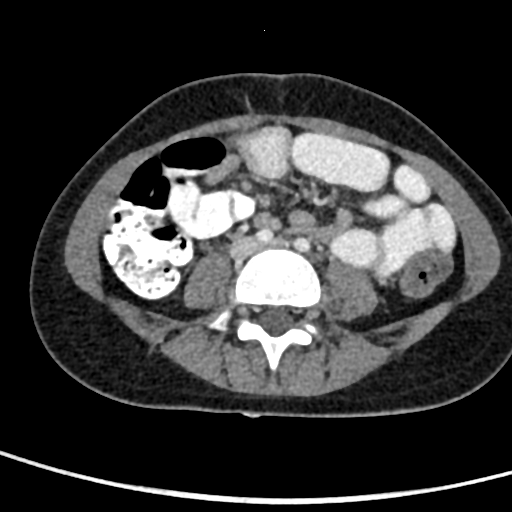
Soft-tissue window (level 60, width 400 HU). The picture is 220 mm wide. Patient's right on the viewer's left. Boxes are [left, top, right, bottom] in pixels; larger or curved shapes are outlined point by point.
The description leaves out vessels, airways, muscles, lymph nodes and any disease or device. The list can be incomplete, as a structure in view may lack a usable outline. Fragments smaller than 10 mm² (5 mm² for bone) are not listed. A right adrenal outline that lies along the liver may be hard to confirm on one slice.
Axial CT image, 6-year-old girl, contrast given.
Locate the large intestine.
Outline 152,155 162,162 171,183 167,217 191,238 193,256 179,267 181,277 175,289 162,297 149,299 133,292 117,275 104,253 102,236 106,217 118,191 136,167; [398, 248, 453, 298]; 19.3 cm².
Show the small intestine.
Outline 270,125 283,126 292,136 302,132 322,134 379,150 389,158 387,180 377,189 360,191 302,173 293,165 282,177 264,177 248,170 243,162 214,184 208,184 202,173 192,180 203,193 235,190 251,197 255,210 219,235 209,238 191,236 169,215 173,182 159,154 160,149 171,142 195,136 227,137; [253, 212, 281, 230]; outline 402,165 423,175 430,190 427,202 441,204 451,217 455,236 451,251 436,246 422,247 411,253 392,274 377,278 371,270 357,268 341,260 315,237 284,233 290,227 288,215 291,212 308,212 315,218 314,224 321,227 334,223 339,208 351,215 353,228 378,233 388,220 371,215 362,207 382,194 398,193 392,175; 40.9 cm².
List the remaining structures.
Bones: [211, 312, 228, 329]; outline 266,250 287,250 307,261 319,284 319,299 308,306 236,301 236,283 241,271 252,257; outline 243,321 247,321 260,326 268,335 272,337 281,336 291,329 300,329 307,332 311,336 311,341 308,344 299,344 294,342 288,344 282,351 276,367 273,369 270,366 264,348 259,340 242,340 238,337 237,332
Skin surface: outline 242,72 322,74 380,94 426,124 510,206 511,357 508,365 465,397 424,411 371,417 242,417 146,408 115,401 84,386 57,364 39,337 29,299 34,249 54,202 85,162 150,102 187,82